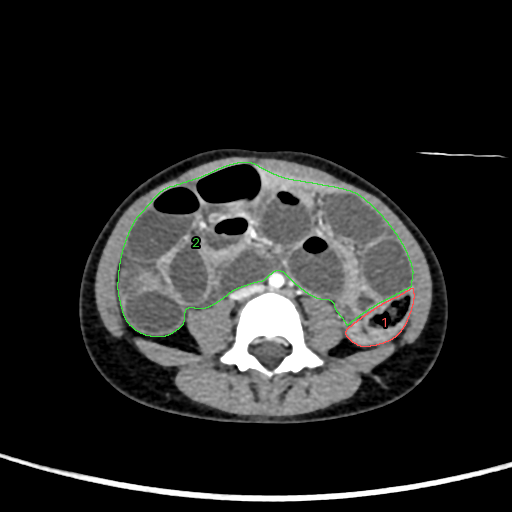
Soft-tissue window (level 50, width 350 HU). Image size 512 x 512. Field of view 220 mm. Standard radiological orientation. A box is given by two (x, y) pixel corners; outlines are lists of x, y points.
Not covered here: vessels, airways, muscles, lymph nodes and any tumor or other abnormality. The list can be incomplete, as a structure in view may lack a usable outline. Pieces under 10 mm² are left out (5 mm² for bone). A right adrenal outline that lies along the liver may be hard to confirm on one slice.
Transverse CT slice, girl, 5 years old, contrast given.
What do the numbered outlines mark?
1: large intestine
2: small intestine
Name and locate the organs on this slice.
| Structure | Location |
|---|---|
| Small intestine | outline (237, 162) (251, 162) (285, 178) (343, 188) (363, 197) (383, 216) (403, 244) (413, 271) (411, 286) (346, 325) (330, 300) (308, 294) (282, 271) (276, 270) (264, 280) (239, 287) (208, 307) (187, 308) (183, 324) (168, 335) (150, 336) (135, 330) (123, 315) (117, 289) (120, 257) (134, 220) (163, 189) |
| Large intestine | outline (410, 288) (413, 288) (414, 293) (411, 311) (405, 325) (395, 337) (376, 345) (360, 346) (346, 336) (346, 329) (354, 322) (377, 306) |
| Bones | outline (269, 292) (283, 296) (293, 304) (299, 316) (303, 342) (321, 360) (321, 364) (313, 367) (306, 365) (296, 372) (289, 370) (277, 373) (275, 370) (293, 351) (292, 344) (279, 335) (271, 338) (259, 335) (247, 345) (246, 349) (271, 373) (270, 375) (254, 368) (242, 371) (235, 363) (225, 363) (221, 360) (235, 344) (240, 314) (246, 304) |
| Skin surface | outline (219, 150) (295, 151) (325, 158) (370, 182) (415, 224) (437, 258) (447, 296) (447, 322) (441, 348) (431, 368) (415, 387) (387, 405) (348, 417) (305, 423) (240, 424) (187, 417) (142, 405) (118, 391) (99, 372) (86, 349) (79, 317) (82, 275) (98, 235) (118, 206) (146, 181) (186, 158) |